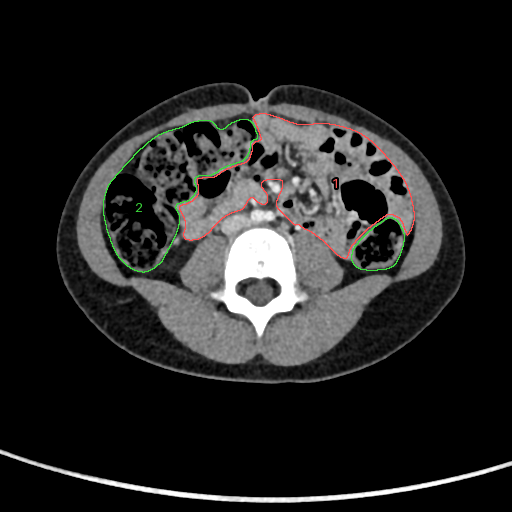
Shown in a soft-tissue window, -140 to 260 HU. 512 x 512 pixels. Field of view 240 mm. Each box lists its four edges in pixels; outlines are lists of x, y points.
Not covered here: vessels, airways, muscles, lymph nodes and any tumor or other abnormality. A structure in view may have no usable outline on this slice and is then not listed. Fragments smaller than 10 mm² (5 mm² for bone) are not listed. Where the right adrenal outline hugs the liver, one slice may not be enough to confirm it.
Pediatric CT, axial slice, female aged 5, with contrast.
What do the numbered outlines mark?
1: small intestine
2: large intestine
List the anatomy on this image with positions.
Small intestine at outline (259, 113) (297, 124) (335, 124) (355, 130) (371, 140) (407, 185) (414, 211) (409, 233) (406, 234) (398, 217) (387, 214) (355, 241) (346, 258) (340, 257) (313, 233) (293, 224) (277, 208) (282, 181) (267, 179) (261, 183) (267, 194) (265, 204) (251, 197) (242, 209) (223, 217) (204, 236) (185, 239) (185, 221) (179, 206) (197, 195) (197, 178) (213, 177) (249, 158) (252, 144) (261, 138) (252, 117); about 39.6 cm² on this slice. Large intestine at outline (239, 119) (250, 120) (257, 133) (247, 156) (211, 175) (199, 175) (194, 179) (194, 195) (175, 207) (179, 214) (178, 228) (159, 264) (144, 272) (127, 266) (116, 254) (104, 220) (103, 199) (110, 181) (140, 148) (158, 134) (198, 120) (210, 120) (222, 129); left=351, top=217, right=404, bottom=270; about 30.9 cm² on this slice. Skeleton at outline (256, 230) (272, 230) (287, 242) (295, 271) (295, 293) (298, 297) (303, 296) (291, 309) (274, 313) (260, 335) (247, 316) (230, 311) (222, 299) (213, 295) (220, 294) (225, 289) (225, 266) (232, 244) (244, 232) with a hole (250, 276) (274, 278) (281, 285) (281, 293) (265, 306) (254, 306) (234, 290) (239, 280). Outer skin contour: outline (213, 83) (236, 84) (255, 93) (285, 85) (304, 85) (337, 94) (398, 130) (435, 169) (459, 219) (465, 252) (464, 270) (451, 301) (403, 347) (368, 367) (317, 382) (216, 380) (179, 373) (135, 357) (109, 340) (75, 303) (60, 273) (56, 243) (62, 211) (79, 175) (96, 152) (134, 118) (176, 94).